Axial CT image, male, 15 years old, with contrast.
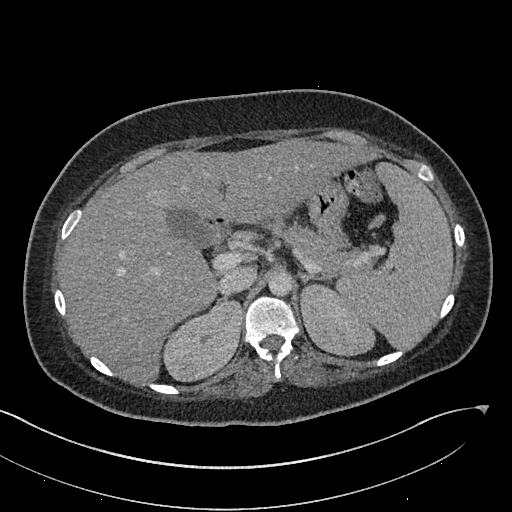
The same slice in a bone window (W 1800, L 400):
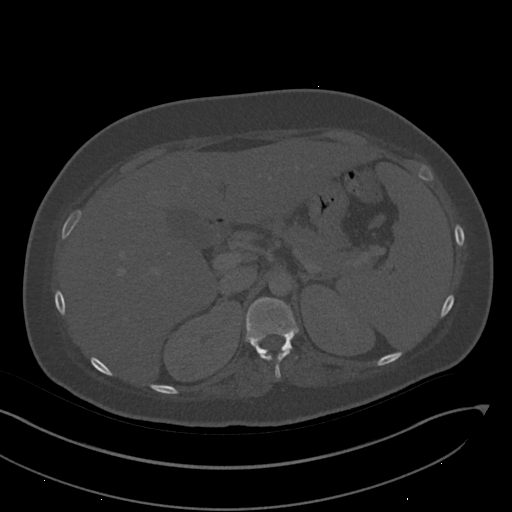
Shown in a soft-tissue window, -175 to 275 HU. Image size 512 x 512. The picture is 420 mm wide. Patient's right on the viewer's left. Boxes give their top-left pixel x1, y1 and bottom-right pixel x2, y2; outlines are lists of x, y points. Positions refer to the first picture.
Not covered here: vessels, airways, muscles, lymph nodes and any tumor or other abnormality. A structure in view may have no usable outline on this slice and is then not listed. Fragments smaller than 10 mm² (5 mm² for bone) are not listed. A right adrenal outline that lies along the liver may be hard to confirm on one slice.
On this slice:
[{"structure": "spinal canal", "location": ["x1=262 y1=334 x2=283 y2=350"]},
{"structure": "liver", "location": ["outline [290, 140, 348, 144, 372, 149, 381, 155, 340, 171, 288, 215, 266, 225, 234, 223, 225, 215, 207, 217, 185, 205, 161, 205, 159, 214, 163, 226, 195, 248, 214, 277, 216, 292, 212, 302, 183, 318, 168, 331, 161, 347, 158, 374, 151, 381, 140, 382, 123, 377, 87, 350, 70, 328, 58, 264, 62, 249, 91, 202, 120, 179, 171, 152, 228, 153]"]},
{"structure": "gallbladder", "location": ["x1=161 y1=205 x2=215 y2=248"]},
{"structure": "spleen", "location": ["outline [380, 162, 388, 162, 409, 172, 432, 192, 444, 211, 452, 241, 451, 279, 439, 317, 422, 339, 405, 350, 391, 345, 336, 289, 336, 283, 342, 277, 391, 269, 388, 255, 399, 212, 378, 177, 376, 166]"]},
{"structure": "stomach", "location": ["x1=307 y1=181 x2=352 y2=250"]},
{"structure": "pancreas", "location": ["outline [276, 223, 287, 223, 315, 232, 342, 252, 346, 252, 354, 247, 358, 248, 361, 254, 351, 263, 354, 268, 361, 267, 376, 256, 379, 257, 370, 269, 362, 273, 323, 278, 321, 276, 321, 267, 315, 261, 274, 232, 272, 226]"]},
{"structure": "duodenum", "location": ["x1=212 y1=216 x2=231 y2=244"]},
{"structure": "large intestine", "location": ["x1=343 y1=165 x2=383 y2=205", "x1=367 y1=213 x2=386 y2=229"]},
{"structure": "left adrenal gland", "location": ["x1=299 y1=273 x2=322 y2=285"]},
{"structure": "right kidney", "location": ["outline [229, 300, 237, 301, 241, 306, 239, 342, 230, 359, 219, 370, 195, 381, 181, 382, 174, 379, 163, 362, 164, 348, 170, 335, 190, 318, 205, 314, 216, 305]"]},
{"structure": "left kidney", "location": ["outline [312, 283, 326, 286, 336, 292, 369, 324, 376, 337, 371, 349, 360, 354, 346, 356, 321, 349, 314, 343, 304, 325, 299, 303, 302, 289]"]},
{"structure": "bones", "location": ["x1=55 y1=291 x2=65 y2=314", "outline [74, 210, 81, 211, 81, 219, 63, 238, 62, 228, 70, 216, 70, 213]", "outline [92, 357, 97, 358, 107, 367, 112, 374, 108, 375, 98, 370, 91, 362]", "x1=150 y1=384 x2=177 y2=393", "x1=246 y1=298 x2=298 y2=361", "x1=275 y1=364 x2=280 y2=377", "outline [396, 352, 401, 352, 401, 354, 396, 359, 388, 363, 378, 365, 377, 362, 380, 358]", "x1=418 y1=164 x2=432 y2=180", "outline [450, 295, 453, 296, 453, 303, 450, 309, 443, 316, 441, 316, 441, 311, 444, 302]", "x1=454 y1=225 x2=464 y2=245"]},
{"structure": "skin surface", "location": ["outline [293, 89, 343, 92, 388, 108, 438, 144, 465, 177, 485, 218, 493, 259, 489, 309, 483, 328, 467, 354, 446, 369, 372, 401, 281, 425, 196, 427, 136, 419, 103, 409, 50, 378, 34, 354, 26, 329, 22, 297, 24, 266, 38, 209, 77, 150, 107, 126, 147, 108, 193, 98]"]}]